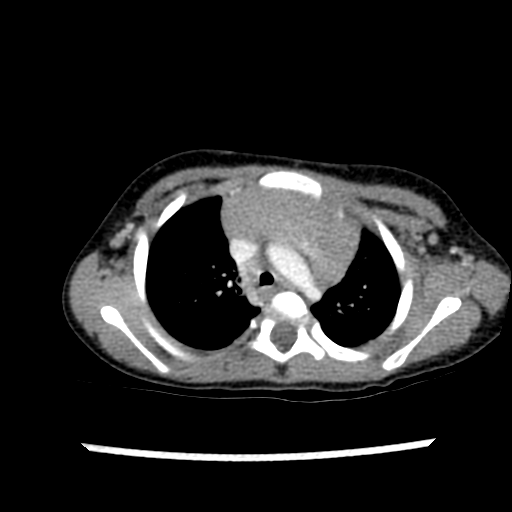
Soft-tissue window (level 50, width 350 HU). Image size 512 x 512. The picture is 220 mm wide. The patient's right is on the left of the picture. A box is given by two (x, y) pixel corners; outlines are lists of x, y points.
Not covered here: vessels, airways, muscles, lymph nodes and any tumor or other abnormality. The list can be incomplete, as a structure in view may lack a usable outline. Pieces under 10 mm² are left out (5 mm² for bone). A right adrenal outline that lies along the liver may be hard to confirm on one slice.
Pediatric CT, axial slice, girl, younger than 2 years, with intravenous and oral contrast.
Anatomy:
Vertebral canal at (270, 322)-(296, 348). Right lung at outline (215, 197) (221, 201) (219, 222) (234, 263) (235, 275) (226, 285) (239, 291) (258, 312) (227, 345) (204, 349) (180, 341) (157, 318) (148, 299) (146, 271) (150, 248) (162, 226) (179, 210); area 20.5 cm². Left lung: outline (367, 235) (375, 238) (387, 251) (397, 277) (399, 294) (391, 319) (378, 334) (357, 343) (343, 345) (325, 333) (312, 307) (328, 290) (343, 280) with a hole (337, 301) (343, 305) (352, 301) (354, 306) (344, 308) (342, 315) (335, 310); area 10.3 cm². The esophagus is at (256, 285)-(274, 300). Right breast: outline (195, 150) (233, 152) (258, 158) (259, 161) (240, 164) (198, 165) (165, 175) (153, 184) (116, 233) (105, 234) (100, 230) (100, 225) (111, 208) (146, 170) (170, 156); area 5.4 cm². The left breast is at outline (301, 163) (383, 167) (419, 176) (434, 185) (447, 197) (467, 225) (467, 231) (462, 237) (459, 236) (442, 212) (419, 193) (380, 183) (353, 181) (316, 173) (299, 168) (297, 166); area 5.0 cm². Bone: outline (104, 306) (111, 306) (118, 312) (123, 322) (133, 336) (167, 368) (166, 371) (161, 371) (120, 328) (108, 323) (102, 317) (100, 310); (134, 234)-(148, 298); outline (182, 194) (184, 197) (184, 201) (179, 208) (162, 223) (157, 225) (157, 222) (160, 219) (163, 211); (157, 338)-(171, 349); outline (266, 319) (273, 322) (269, 334) (269, 340) (283, 356) (285, 356) (292, 348) (297, 339) (298, 331) (301, 328) (303, 328) (309, 338) (320, 347) (320, 344) (313, 337) (311, 332) (314, 324) (317, 323) (324, 335) (332, 342) (341, 347) (358, 352) (363, 357) (356, 360) (342, 360) (332, 357) (325, 350) (320, 359) (316, 359) (307, 351) (300, 351) (282, 360) (275, 359) (257, 350) (253, 346) (261, 331) (261, 324); outline (275, 172) (289, 172) (305, 176) (319, 184) (321, 190) (320, 193) (316, 195) (311, 192) (306, 192) (300, 189) (266, 186) (260, 182) (260, 180) (263, 177); (273, 292)-(306, 317); (379, 224)-(404, 267); outline (446, 297) (458, 298) (461, 302) (459, 307) (429, 329) (409, 351) (401, 364) (386, 369) (383, 366) (384, 362) (390, 356) (405, 347) (423, 331) (432, 318) (440, 302); (393, 283)-(412, 327). The body surface (skin) is at outline (198, 148) (247, 150) (325, 163) (383, 164) (409, 170) (434, 182) (479, 233) (510, 261) (507, 300) (510, 306) (495, 336) (474, 355) (444, 369) (349, 393) (178, 389) (141, 381) (110, 366) (80, 340) (66, 318) (62, 292) (68, 271) (106, 213) (141, 172) (164, 158).